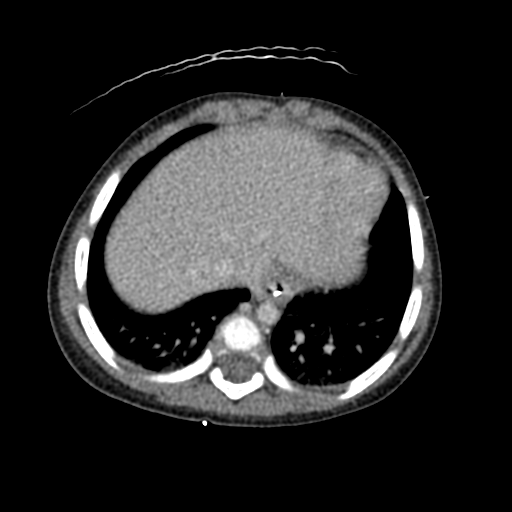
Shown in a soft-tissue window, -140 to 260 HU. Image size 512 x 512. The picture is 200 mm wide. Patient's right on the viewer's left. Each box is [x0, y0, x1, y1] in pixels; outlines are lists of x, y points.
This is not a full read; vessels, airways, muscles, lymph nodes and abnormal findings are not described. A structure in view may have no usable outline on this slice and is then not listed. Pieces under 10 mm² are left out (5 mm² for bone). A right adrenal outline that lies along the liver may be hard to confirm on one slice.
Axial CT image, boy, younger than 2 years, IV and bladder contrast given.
On this slice:
[{"structure": "vertebral canal", "location": ["[222, 352, 255, 382]"]},
{"structure": "right lung", "location": ["outline 197,127 204,129 163,154 133,187 110,220 102,244 105,280 119,304 140,317 165,316 197,298 216,292 236,290 245,292 247,296 221,315 215,313 210,317 211,333 203,344 198,341 202,330 193,321 186,343 175,337 170,342 155,341 142,351 132,347 118,348 100,328 88,295 88,262 96,230 129,170 172,137"], "area": "area 11.2 cm²"},
{"structure": "left lung", "location": ["outline 393,189 401,194 405,204 412,260 409,296 393,339 374,362 343,381 292,377 279,365 272,351 270,340 274,328 287,305 297,296 310,292 328,294 357,285 363,279 372,246 370,238"], "area": "area 20.2 cm²"},
{"structure": "heart", "location": ["outline 330,134 341,134 370,149 381,160 387,172 389,195 369,230 365,251 356,248 337,230 328,211 322,183 321,156"], "area": "area 8.5 cm²"},
{"structure": "esophagus", "location": ["[254, 272, 295, 303]"], "area": "area 1.6 cm²"},
{"structure": "liver", "location": ["outline 270,124 292,126 322,137 319,176 325,209 339,236 363,254 361,272 348,283 321,287 274,265 248,283 210,289 161,311 148,312 126,303 108,277 105,246 112,226 139,185 167,156 198,136"], "area": "area 49.6 cm²"},
{"structure": "bone", "location": ["[75, 237, 89, 289]", "outline 81,304 90,313 99,332 113,352 112,359 116,367 110,365 101,356 87,336 79,314 79,306", "[90, 173, 118, 223]", "outline 206,350 210,351 211,361 207,367 200,373 188,379 176,382 157,381 151,378 153,376 171,374 193,364 203,356", "outline 215,368 219,369 222,374 222,377 226,381 232,383 238,384 247,382 257,372 262,375 263,381 261,385 254,390 241,397 233,399 217,387 212,381 210,374", "[222, 317, 259, 349]", "[264, 356, 291, 389]", "outline 390,352 395,353 393,360 388,367 373,382 350,397 343,399 340,397 348,390 353,380", "[400, 288, 421, 338]", "[408, 205, 423, 269]"]},
{"structure": "body surface (skin)", "location": ["outline 218,91 309,97 341,105 375,123 406,156 434,232 440,264 440,307 431,340 420,361 406,379 381,400 341,416 305,424 265,427 211,425 147,411 108,396 87,383 62,352 49,315 49,272 59,236 77,200 112,153 140,125 180,103"]}]